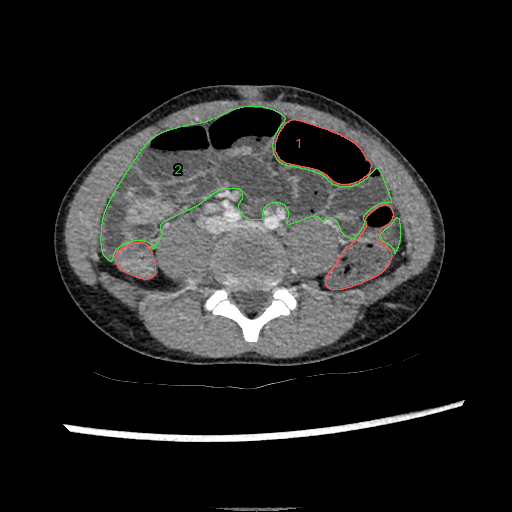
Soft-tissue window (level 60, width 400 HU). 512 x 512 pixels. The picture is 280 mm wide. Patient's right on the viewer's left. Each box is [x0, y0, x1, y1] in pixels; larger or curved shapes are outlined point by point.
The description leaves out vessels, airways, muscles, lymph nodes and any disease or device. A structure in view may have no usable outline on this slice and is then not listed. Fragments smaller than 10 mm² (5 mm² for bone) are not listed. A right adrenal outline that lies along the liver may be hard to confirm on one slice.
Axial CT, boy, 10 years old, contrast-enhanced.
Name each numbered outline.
1: large intestine
2: small intestine
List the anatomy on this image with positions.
- Small intestine: outline 243,106 267,107 285,117 272,144 273,153 283,164 318,172 339,186 357,184 378,168 391,202 382,202 371,208 363,217 363,227 351,239 340,231 332,217 322,221 314,215 287,224 288,211 279,202 268,204 261,219 249,219 238,209 242,192 237,188 221,189 198,205 164,221 160,225 162,235 154,248 143,240 129,241 117,248 112,260 108,260 100,243 103,214 119,182 144,145 163,131 204,122; outline 396,217 399,218 400,223 400,240 397,250 394,253 393,249 379,238 379,235 385,228 391,224
- Large intestine: [115, 242, 155, 279]; outline 291,119 328,129 354,142 371,163 369,173 354,183 339,184 316,169 280,160 275,152 275,141 283,125; outline 383,204 389,205 393,212 391,221 381,229 377,236 377,239 391,251 392,256 388,266 378,275 361,283 342,289 330,289 325,284 326,275 335,265 343,250 363,231 366,225 366,216
- Bones: outline 277,289 287,290 296,301 295,307 291,309 287,315 280,315 266,322 260,328 256,341 247,341 244,338 242,328 236,321 225,316 214,314 206,307 206,302 216,291 224,290 227,293 226,298 229,302 233,304 242,315 253,320 259,317 266,308 271,305 275,299 273,294
- Skin surface: outline 215,85 291,86 330,98 376,128 420,175 441,215 443,259 428,297 401,327 370,345 315,363 289,366 244,363 196,365 166,361 134,351 100,330 77,306 60,275 54,245 56,218 69,187 104,146 145,114 179,94